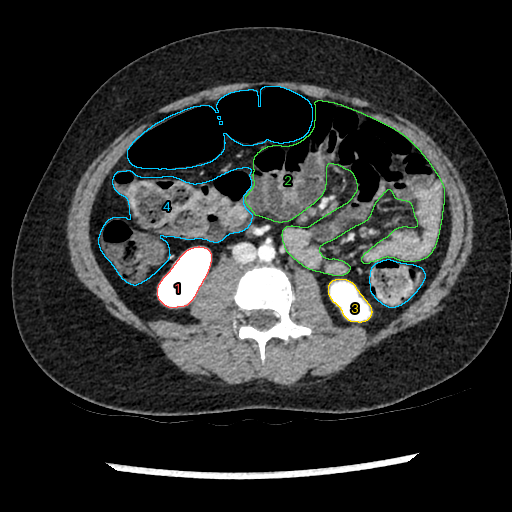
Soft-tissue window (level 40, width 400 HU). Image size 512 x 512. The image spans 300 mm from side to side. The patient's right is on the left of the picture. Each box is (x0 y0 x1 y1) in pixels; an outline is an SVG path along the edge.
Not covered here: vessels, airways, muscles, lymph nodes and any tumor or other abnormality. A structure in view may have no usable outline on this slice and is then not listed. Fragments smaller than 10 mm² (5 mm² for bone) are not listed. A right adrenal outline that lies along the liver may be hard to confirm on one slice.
Transverse CT slice, 6-year-old female, IV contrast given.
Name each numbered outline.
1: right kidney
2: small intestine
3: left kidney
4: large intestine
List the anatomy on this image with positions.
The large intestine is at outline M242 167L251 169V186L243 196V203L252 218L244 230L230 233L218 242L161 235L168 244L169 258L154 274L136 285L122 279L100 250L98 237L105 222L112 217L130 218L127 199L112 184L117 171L130 170L141 177L173 176L195 184Z; outline M264 86L284 87L309 101L312 121L303 137L283 143L267 139L262 143L242 145L224 133L221 154L201 165L158 169L136 167L129 162L127 149L155 123L193 106L209 105L217 112L218 100L239 90H256L259 106L260 89Z; (369 259 425 307). The right kidney is at (157 246 211 307). Small intestine: outline M317 100L341 104L394 128L429 161L443 184L444 204L438 238L427 257L403 261L387 256L369 263L361 261L365 252L394 229L417 225L411 204L395 198L389 189L375 203L367 220L320 246L319 251L324 257L347 263L350 266L347 273L332 275L309 269L286 251L281 235L286 226L307 227L346 203L356 191L353 174L337 164L329 163L326 167L322 195L288 221L278 222L255 215L246 204L245 196L254 184V156L267 146H288L307 136L314 126V102Z. The left kidney is at (328 279 372 322). The bones are at outline M262 267L274 268L285 275L293 297L288 316L297 326L311 330L308 335L304 334L297 337L289 335L286 340L277 336L271 337L265 343L263 359L258 342L253 338H241L239 330L243 326H249L258 331H267L278 324L281 317L270 308L248 310L241 308L234 298L241 278L248 271Z. Skin surface at outline M253 26L312 30L367 44L409 66L454 109L493 167L510 213V298L501 319L482 350L455 375L404 401L372 411L322 414L248 409L158 417L129 415L80 399L55 382L33 359L14 316V251L36 188L82 107L123 67L157 48L184 38L215 30Z.